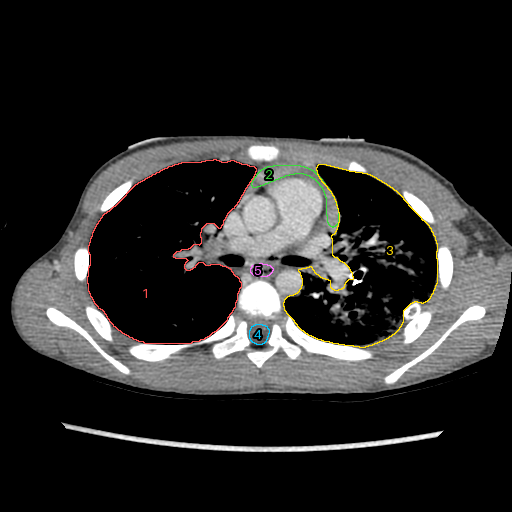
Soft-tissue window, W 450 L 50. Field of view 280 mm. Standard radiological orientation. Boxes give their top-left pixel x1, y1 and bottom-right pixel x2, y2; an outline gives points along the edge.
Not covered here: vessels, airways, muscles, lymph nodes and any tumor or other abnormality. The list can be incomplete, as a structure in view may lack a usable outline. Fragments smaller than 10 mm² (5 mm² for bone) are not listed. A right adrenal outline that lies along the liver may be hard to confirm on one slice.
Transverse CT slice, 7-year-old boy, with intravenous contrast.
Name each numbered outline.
1: right lung
2: thymus
3: left lung
4: vertebral canal
5: esophagus
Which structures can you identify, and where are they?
[{"structure": "right lung", "location": ["outline [213, 159, 222, 162, 234, 160, 254, 166, 256, 171, 221, 227, 207, 223, 201, 229, 199, 245, 177, 251, 173, 256, 186, 258, 184, 267, 187, 270, 198, 262, 230, 268, 241, 282, 235, 307, 216, 331, 199, 341, 144, 343, 133, 339, 113, 326, 88, 291, 88, 245, 92, 232, 102, 215, 138, 182, 174, 164]"]},
{"structure": "vertebral canal", "location": ["x1=249 y1=324 x2=269 y2=344"]},
{"structure": "esophagus", "location": ["x1=250 y1=263 x2=273 y2=276"]},
{"structure": "thymus", "location": ["outline [273, 165, 300, 165, 313, 170, 322, 179, 335, 199, 338, 209, 338, 223, 333, 227, 328, 224, 326, 215, 326, 198, 324, 192, 319, 184, 308, 175, 302, 173, 290, 174, 263, 185, 252, 187, 251, 182, 256, 174, 261, 169]"]},
{"structure": "left lung", "location": ["outline [318, 164, 367, 173, 386, 183, 429, 225, 437, 243, 437, 283, 430, 298, 423, 303, 411, 303, 403, 311, 403, 322, 394, 334, 365, 347, 332, 343, 308, 335, 284, 310, 284, 299, 301, 287, 298, 269, 311, 266, 321, 277, 330, 280, 330, 286, 335, 290, 353, 278, 349, 268, 332, 255, 331, 235, 337, 228, 339, 213, 334, 197, 317, 174]"]},
{"structure": "bone", "location": ["outline [50, 307, 55, 308, 85, 330, 106, 354, 125, 366, 128, 369, 128, 372, 124, 373, 120, 371, 107, 360, 87, 339, 74, 329, 67, 326, 59, 326, 51, 321, 46, 313, 48, 308]", "x1=74 y1=249 x2=88 y2=279", "outline [89, 307, 97, 310, 107, 320, 109, 324, 109, 334, 111, 339, 108, 340, 102, 337, 92, 325, 86, 312, 87, 308]", "outline [127, 182, 130, 183, 130, 187, 127, 191, 112, 206, 105, 210, 101, 209, 103, 201, 110, 193]", "x1=131 y1=344 x2=183 y2=361", "x1=206 y1=316 x2=235 y2=341", "outline [242, 321, 246, 323, 246, 334, 249, 343, 241, 350, 233, 351, 222, 357, 217, 358, 214, 355, 214, 346, 233, 337, 237, 333, 236, 329, 240, 322]", "x1=240 y1=280 x2=280 y2=316", "outline [275, 325, 278, 326, 281, 330, 281, 337, 288, 343, 296, 346, 300, 351, 298, 355, 293, 359, 286, 353, 283, 347, 280, 345, 263, 362, 261, 366, 258, 367, 248, 357, 248, 354, 258, 351, 267, 352, 271, 351, 274, 348, 272, 345, 270, 345, 268, 341, 272, 329]", "x1=249 y1=146 x2=278 y2=160", "outline [288, 318, 290, 318, 294, 325, 303, 333, 316, 340, 335, 345, 356, 348, 366, 352, 369, 356, 360, 360, 346, 360, 334, 358, 325, 354, 310, 352, 302, 345, 297, 343, 288, 334, 285, 325]", "x1=349 y1=162 x2=364 y2=171", "outline [473, 305, 482, 306, 485, 310, 485, 313, 480, 318, 480, 320, 467, 320, 462, 322, 456, 328, 453, 329, 431, 353, 409, 367, 395, 381, 390, 383, 386, 382, 385, 378, 387, 376, 413, 360, 432, 346, 455, 323, 460, 316, 469, 307]", "outline [405, 192, 415, 196, 422, 201, 430, 211, 434, 220, 430, 222, 424, 219, 404, 197]", "outline [424, 312, 427, 312, 430, 315, 429, 323, 418, 337, 413, 341, 406, 343, 406, 326, 413, 317, 418, 316]", "x1=438 y1=247 x2=453 y2=286"]},
{"structure": "body surface (skin)", "location": ["outline [207, 135, 356, 138, 398, 148, 436, 170, 510, 240, 510, 301, 491, 351, 477, 363, 449, 375, 378, 393, 188, 395, 110, 381, 33, 350, 14, 325, 11, 312, 14, 289, 27, 268, 63, 233, 94, 173, 111, 158, 143, 140]"]}]